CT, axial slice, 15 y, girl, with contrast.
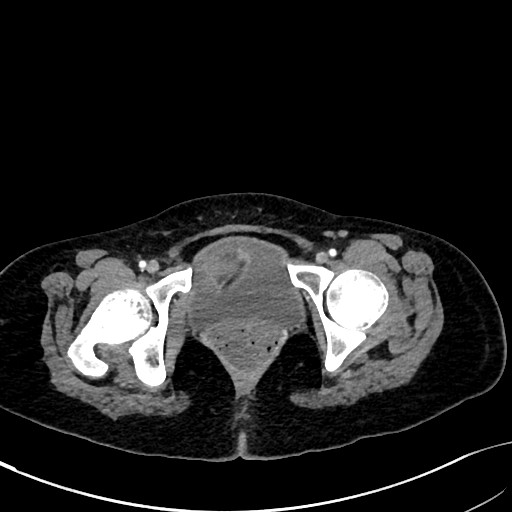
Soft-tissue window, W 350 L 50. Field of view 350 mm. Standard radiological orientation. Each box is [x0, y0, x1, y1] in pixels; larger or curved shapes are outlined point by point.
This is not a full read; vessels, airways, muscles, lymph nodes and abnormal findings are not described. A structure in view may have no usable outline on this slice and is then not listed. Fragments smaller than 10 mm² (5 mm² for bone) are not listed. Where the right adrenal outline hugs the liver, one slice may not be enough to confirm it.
On this slice:
Right proximal femur: outline 129,290 135,290 145,297 151,308 151,318 136,336 127,341 94,343 93,354 107,365 107,369 98,376 84,374 68,356 69,347 107,295
Urinary bladder: outline 236,236 257,238 285,251 288,277 301,299 303,321 300,324 288,326 259,317 234,317 199,331 190,328 187,318 190,297 202,289 230,284 248,263 247,255 235,248 220,252 202,269 193,266 193,259 209,244
Large intestine: [192, 250, 246, 289]
Rectum: outline 238,323 264,323 278,328 283,333 273,354 255,373 244,373 233,367 208,341 210,335 217,329
Left femoral head: outline 356,269 367,270 376,275 384,284 389,298 383,314 361,330 342,326 331,316 327,307 327,291 332,282 343,272
Other bones: outline 188,268 191,269 191,286 189,290 186,292 175,291 168,304 168,322 162,352 165,378 158,385 152,386 138,377 129,351 132,344 151,327 155,327 159,321 158,311 146,289 166,276; outline 289,264 320,266 332,272 332,281 321,293 322,309 325,316 344,328 362,331 365,335 365,338 332,371 329,371 325,366 327,338 317,307 307,290 297,287 292,283 288,271
Outer skin contour: outline 236,192 273,194 335,214 384,220 432,234 456,247 479,270 501,313 509,353 499,379 484,393 403,431 367,437 334,449 266,461 232,459 214,462 138,455 56,431 0,408 1,268 22,254 51,242 113,230 194,198